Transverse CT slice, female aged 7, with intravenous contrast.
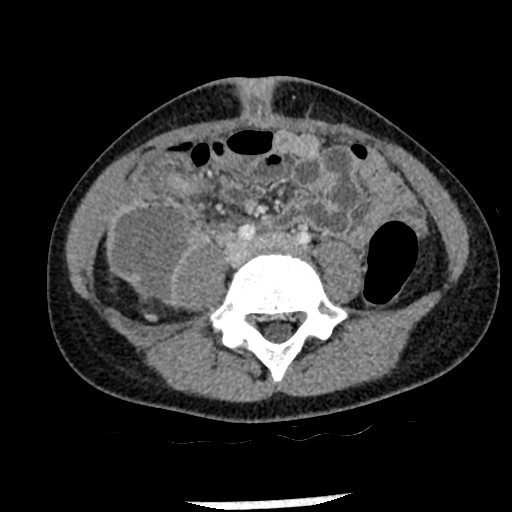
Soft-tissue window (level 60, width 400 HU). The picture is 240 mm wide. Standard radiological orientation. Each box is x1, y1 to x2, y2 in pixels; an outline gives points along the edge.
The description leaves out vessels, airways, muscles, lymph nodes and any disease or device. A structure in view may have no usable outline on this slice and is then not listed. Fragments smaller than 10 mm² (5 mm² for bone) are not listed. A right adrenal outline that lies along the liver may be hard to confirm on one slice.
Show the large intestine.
Outline [190, 137, 209, 142, 209, 164, 199, 171, 189, 172, 177, 163, 170, 163, 154, 183, 156, 197, 180, 203, 197, 233, 193, 248, 175, 272, 175, 305, 171, 306, 140, 296, 110, 270, 107, 240, 117, 206, 140, 160, 152, 149]; outline [387, 219, 402, 220, 416, 231, 421, 254, 410, 278, 393, 304, 386, 308, 371, 308, 366, 306, 361, 298, 365, 251, 374, 229].
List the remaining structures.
- Small intestine: outline [240, 128, 283, 129, 358, 140, 377, 148, 425, 208, 429, 219, 427, 237, 420, 238, 416, 228, 400, 217, 383, 218, 360, 249, 331, 234, 314, 230, 304, 221, 297, 221, 284, 229, 258, 228, 255, 223, 257, 216, 281, 210, 288, 204, 296, 187, 296, 182, 288, 177, 272, 182, 261, 197, 250, 202, 230, 202, 203, 191, 168, 198, 157, 195, 156, 182, 165, 168, 176, 165, 188, 174, 203, 172, 213, 161, 210, 136]
- Bones: outline [259, 256, 284, 256, 305, 263, 318, 277, 328, 301, 346, 314, 325, 339, 309, 334, 277, 381, 270, 369, 248, 348, 245, 339, 234, 347, 225, 345, 222, 330, 214, 326, 211, 318, 223, 305, 235, 274] with a hole [297, 310, 307, 313, 306, 320, 289, 339, 280, 343, 266, 340, 243, 320, 247, 313]
- Skin surface: outline [271, 75, 318, 82, 362, 102, 423, 146, 464, 186, 490, 228, 499, 258, 499, 296, 487, 331, 464, 360, 422, 386, 362, 407, 308, 419, 273, 423, 226, 422, 133, 403, 97, 389, 68, 364, 56, 343, 49, 320, 46, 293, 48, 250, 54, 224, 65, 200, 86, 170, 112, 142, 162, 104, 214, 80]